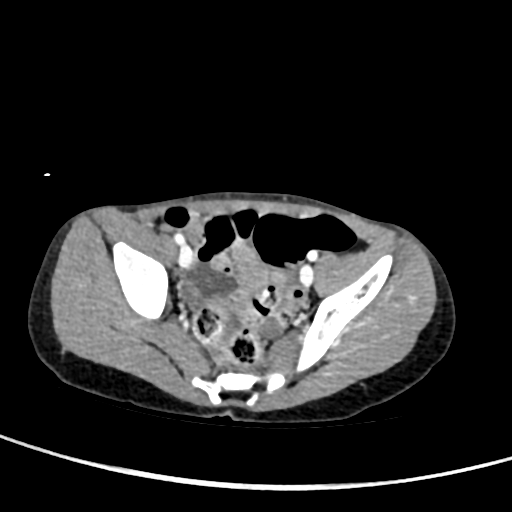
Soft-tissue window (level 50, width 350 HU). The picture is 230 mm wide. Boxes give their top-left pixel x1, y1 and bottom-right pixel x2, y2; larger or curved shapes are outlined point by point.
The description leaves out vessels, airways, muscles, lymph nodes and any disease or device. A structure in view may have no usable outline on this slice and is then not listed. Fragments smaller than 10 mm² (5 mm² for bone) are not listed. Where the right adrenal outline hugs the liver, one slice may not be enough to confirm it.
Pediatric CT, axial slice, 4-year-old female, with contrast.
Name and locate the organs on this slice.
Large bowel: x1=154 y1=205 x2=193 y2=232; x1=192 y1=301 x2=233 y2=346; outline [266, 212, 302, 218, 330, 212, 344, 220, 359, 237, 356, 245, 345, 252, 315, 249, 307, 252, 299, 268, 299, 281, 307, 288, 308, 307, 301, 309, 285, 328, 277, 317, 270, 316, 253, 329, 243, 323, 240, 311, 265, 287, 268, 279, 268, 266, 258, 257, 251, 241, 256, 222]; area 19.0 cm²
Small bowel: outline [249, 206, 257, 208, 258, 214, 248, 240, 266, 268, 266, 278, 263, 286, 238, 310, 241, 325, 236, 327, 227, 305, 216, 299, 199, 300, 197, 290, 180, 277, 180, 269, 190, 267, 194, 260, 194, 251, 186, 232, 197, 217]; area 12.7 cm²
Gonads: x1=181 y1=283 x2=195 y2=301; x1=259 y1=318 x2=282 y2=338; area 1.2 cm²
Rectum: x1=217 y1=327 x2=262 y2=369; area 2.7 cm²
Bone: outline [118, 242, 123, 242, 163, 266, 167, 276, 167, 292, 164, 307, 158, 317, 147, 318, 139, 314, 129, 304, 114, 266, 113, 247]; outline [228, 373, 252, 375, 258, 379, 250, 387, 245, 389, 226, 389, 223, 386, 221, 386, 220, 390, 217, 393, 220, 401, 216, 404, 211, 401, 208, 393, 205, 390, 192, 383, 192, 380, 195, 377, 197, 377, 204, 382, 213, 384, 216, 382, 220, 375]; x1=268 y1=374 x2=284 y2=391; outline [385, 255, 391, 256, 391, 264, 378, 292, 344, 326, 315, 362, 299, 370, 297, 368, 304, 338, 322, 301, 355, 282]
Body surface (skin): outline [210, 192, 295, 195, 340, 212, 389, 222, 410, 232, 435, 257, 451, 290, 454, 329, 443, 356, 425, 376, 396, 397, 346, 419, 315, 423, 248, 423, 153, 411, 93, 395, 54, 375, 41, 361, 30, 339, 28, 305, 41, 262, 58, 230, 73, 216, 90, 208, 172, 202]